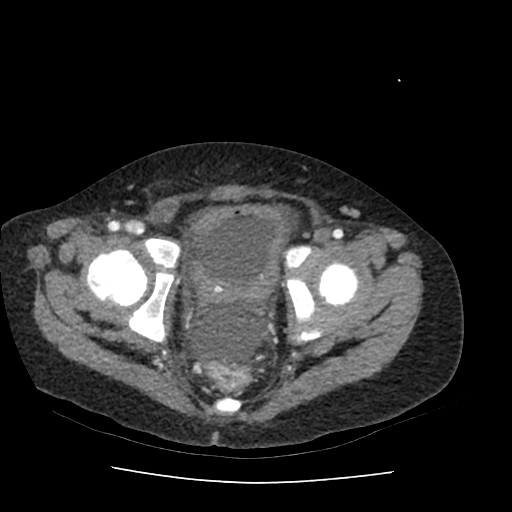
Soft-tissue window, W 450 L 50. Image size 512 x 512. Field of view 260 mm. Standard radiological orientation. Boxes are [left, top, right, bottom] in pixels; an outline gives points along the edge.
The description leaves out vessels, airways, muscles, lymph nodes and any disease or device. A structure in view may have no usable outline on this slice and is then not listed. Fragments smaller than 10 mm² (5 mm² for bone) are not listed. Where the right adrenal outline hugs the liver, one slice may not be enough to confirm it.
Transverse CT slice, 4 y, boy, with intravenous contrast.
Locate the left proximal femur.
Outline 334,264 343,264 349,267 353,272 356,280 356,288 352,297 341,305 331,305 327,303 323,298 320,290 322,274 326,268.
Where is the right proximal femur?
Outline 117,250 124,250 133,256 142,268 147,281 140,297 127,306 95,297 88,290 87,276 93,261 103,253.
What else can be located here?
- Urinary bladder: outline 236,202 279,203 294,210 294,227 283,248 275,286 267,297 255,300 197,297 191,288 188,267 189,239 194,220 205,208 with a hole 241,215 263,217 274,225 274,236 264,264 250,278 225,279 214,276 201,261 200,244 217,224
- Rectum: outline 210,359 228,361 246,366 253,374 253,383 250,388 242,395 236,397 223,395 214,390 207,383 202,372 202,364
- Other bones: outline 159,272 171,274 173,276 173,280 164,302 162,316 164,335 160,341 156,341 133,330 129,325 129,319 153,293 156,274; outline 153,238 167,240 174,243 178,247 179,251 172,267 165,267 161,263 156,263 150,255 145,243 147,240; [217, 398, 239, 411]; [286, 247, 310, 267]; outline 290,279 298,279 303,282 311,295 311,298 314,303 314,309 309,317 306,319 299,319 296,315 294,303 292,301 292,297 289,293 289,289 287,286 288,280; [299, 330, 319, 340]
- Skin surface: outline 219,141 284,148 330,164 388,199 442,246 459,283 463,341 457,367 438,393 397,417 368,427 288,447 225,449 181,445 129,429 54,397 38,386 18,349 1,300 1,224 19,214 60,202 153,152 184,144